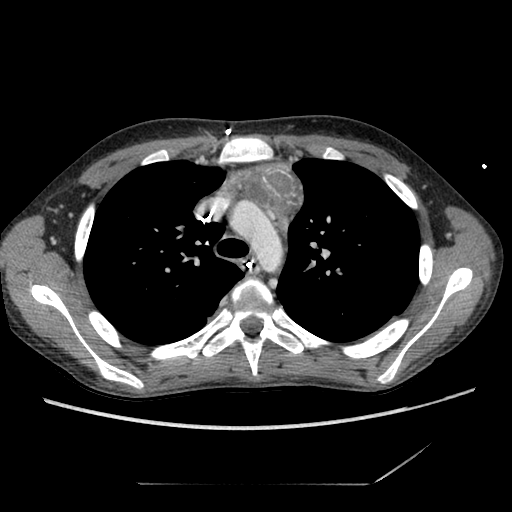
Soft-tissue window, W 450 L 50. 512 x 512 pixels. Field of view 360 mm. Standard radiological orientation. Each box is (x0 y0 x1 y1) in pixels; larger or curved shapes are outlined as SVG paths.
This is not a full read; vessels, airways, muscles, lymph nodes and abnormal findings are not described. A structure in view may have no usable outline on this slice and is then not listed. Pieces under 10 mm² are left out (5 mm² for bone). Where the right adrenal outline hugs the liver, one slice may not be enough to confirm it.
Axial CT, 14 y, male, IV and oral contrast given.
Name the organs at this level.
Right lung, thymus, esophagus, vertebral canal and left lung.
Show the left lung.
Outline M307 158L348 162L368 170L411 211L419 232L417 284L409 302L401 312L393 313L377 328L347 341L325 339L297 323L276 292L288 259V229L304 205V184L293 167Z with a hole M328 214L332 217L330 224L325 222Z with a hole M311 241L326 247L331 252L330 257L324 261L320 251L308 245Z with a hole M310 258L316 260V266L303 272Z with a hole M338 266L344 273L342 276L333 271Z.
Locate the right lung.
Outline M176 160L204 168H218L223 173L220 184L199 198L191 209L196 220L204 225L215 222L223 232L203 242L197 239L194 244L206 246L214 259L235 265L242 272V277L221 297L213 312L205 317L203 325L190 335L168 343H142L127 337L96 306L84 277V256L96 213L106 195L133 170Z with a hole M180 223L186 227V233L175 240L178 232L174 226Z with a hole M181 251L187 255L196 253L202 260L200 266L195 267L191 261L182 264Z.
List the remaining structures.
Thymus: outline M274 162L288 164L302 187L301 203L289 220L284 232L252 198L240 193L218 192L221 184L232 172Z
Esophagus: (240 255 260 275)
Vertebral canal: (241 316 262 333)
Bone: outline M34 285L47 286L57 294L68 311L79 334L98 357L110 365L131 374L137 378L143 385L141 387H136L122 381L108 379L105 377L100 371L93 356L76 335L67 318L57 308L49 304H43L33 297L31 294V287Z; outline M90 207L93 208V218L83 254L78 259L76 257L75 252L76 234L83 215Z; outline M92 312L99 313L113 327L118 337L119 347H116L108 343L94 329L89 320V315Z; (142 150 168 163); outline M224 309L233 317L239 311L251 312L239 322L244 334L243 339L251 344L261 339L260 332L264 326L263 318L255 313L264 312L270 316L277 309H281L292 321L326 343L314 348L305 345L299 353L295 354L266 337L261 343L257 371L254 375L244 346L238 339L210 356H205L202 352L218 334L229 326L230 320L204 342L196 351L194 358L182 355L159 359L152 355L155 349L188 338L200 331Z with a hole M273 318L302 341L300 343L290 334L277 328L273 324Z with a hole M279 334L291 338L292 344L290 346L282 342L278 337Z with a hole M220 337L223 343L213 345L212 343Z; (220 138 271 162); outline M250 279L257 280L267 288L271 295L270 303L266 301L253 286L242 290L239 295V298L234 301L232 297L234 290L238 286Z; (324 148 341 158); outline M398 320H406L407 326L403 333L385 349L373 355L359 358L351 357L344 352V348L361 344L367 341Z; outline M462 267L471 270L472 277L470 282L463 289L452 293L446 299L431 325L405 351L393 377L386 383H380L377 381L376 378L388 369L407 343L433 317L442 300L449 277L458 268Z; outline M387 175L398 179L409 189L415 198L417 205L416 207H412L407 204L390 187L386 181Z; (419 245 432 283)
Body surface (skin): outline M304 115L350 118L395 137L449 183L496 233L503 262L495 295L478 324L455 348L407 383L379 393H354L313 386L244 387L202 389L145 401H129L85 388L18 337L10 324L1 295V232L92 146L119 130L156 119L257 120Z